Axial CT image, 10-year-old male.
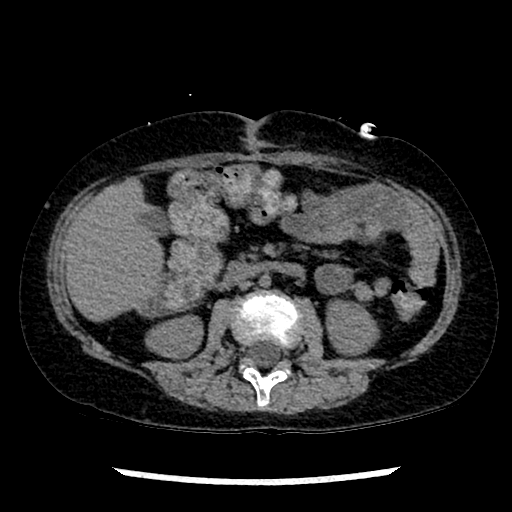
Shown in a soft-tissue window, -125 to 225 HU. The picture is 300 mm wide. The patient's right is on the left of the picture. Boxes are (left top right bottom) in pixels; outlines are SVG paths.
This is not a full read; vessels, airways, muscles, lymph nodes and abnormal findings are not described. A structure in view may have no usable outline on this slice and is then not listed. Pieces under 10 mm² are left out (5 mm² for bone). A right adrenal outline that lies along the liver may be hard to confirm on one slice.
Outlined structures:
Liver at outline M128 178H136L143 186L142 202L132 211L130 221L160 244L163 266L153 292L146 299L106 320L94 321L80 313L70 298L65 274L66 245L76 221L90 203L106 189Z. Gallbladder at (131 205 168 236). The duodenum is at outline M230 261L243 263H295L303 265L305 267V273L303 276H297L276 270H263L251 277L241 279L231 288L225 291H221L218 289V284L222 279L225 269Z. The small bowel is at outline M365 182L381 184L403 195L429 219L438 241L434 285H419L408 275L412 255L403 236L396 230H389L384 240L374 245H364L352 239L314 243L296 239L277 224L284 216L302 210L300 192L304 189L324 194L333 188Z; (314 265 389 301). Large bowel: outline M240 163H254L263 170L269 167L277 169L282 175L283 191L297 198V207L265 225H256L249 219L246 207L237 209L219 203L229 218V232L218 245L225 262L215 285L197 307L158 317L142 316L136 307L156 291L167 269L170 244L178 237L171 229L168 215V179L182 169L207 170Z; (389 278 430 321). Right kidney at (144 314 203 358). Left kidney at outline M333 298H345L356 302L365 308L375 320L379 331V338L366 352L355 356H345L338 354L332 347L327 334L325 308L327 302Z. Bone: outline M256 296H276L282 298L293 306L296 313V318L284 332V340L269 330L270 321L267 318L262 317L258 319L243 315L242 310L244 304Z; outline M247 368H252L262 377H266L275 371H282L286 375V377L283 380L271 387L269 390L267 401L263 405L259 404L258 402V392L255 387L244 376V371Z. Body surface (skin): outline M207 110L249 117L282 110L318 114L346 124L351 131L368 138L385 135L408 142L444 171L468 206L483 237L498 297L497 328L491 352L477 379L459 399L443 409L417 417L346 431L200 433L149 427L109 415L71 401L50 384L34 362L24 340L18 302L24 251L44 203L66 172L107 140L162 118Z.